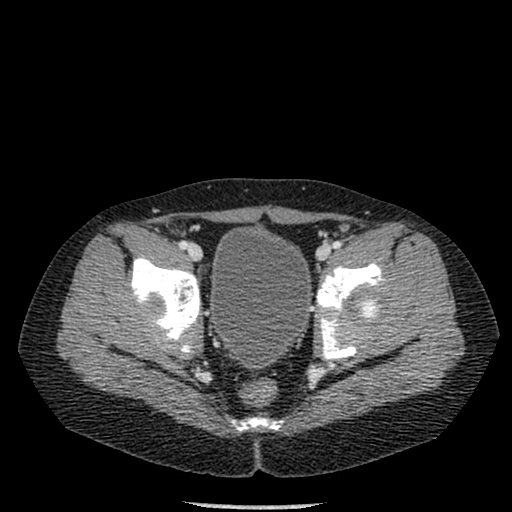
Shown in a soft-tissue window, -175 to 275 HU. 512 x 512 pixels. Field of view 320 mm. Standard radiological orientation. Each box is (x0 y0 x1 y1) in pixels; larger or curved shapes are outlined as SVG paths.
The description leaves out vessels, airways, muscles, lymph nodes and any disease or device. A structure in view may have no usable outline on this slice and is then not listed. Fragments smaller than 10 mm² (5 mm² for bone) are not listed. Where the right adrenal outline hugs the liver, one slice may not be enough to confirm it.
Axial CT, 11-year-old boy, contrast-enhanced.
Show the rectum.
At (238 376 277 408); about 4.0 cm² on this slice.
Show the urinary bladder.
Outline M246 226L268 232L294 247L306 260L311 278L309 311L300 334L280 357L257 368L246 367L229 350L216 329L210 309L212 269L220 239L227 231Z; about 43.9 cm² on this slice.
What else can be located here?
- Skeleton: outline M139 258L147 260L157 267L187 272L195 279L198 289L199 310L195 320L184 328L176 339L167 335L170 328H163L157 323L166 315L167 308L164 298L154 290L150 291L144 297L145 299L139 298L134 293L131 284L133 266Z; (234 420 246 430); (248 418 267 426); (270 420 282 429); outline M370 264H375L380 270V279L374 284L372 285L368 282H365L354 286L341 300V306L338 309L333 306H323L318 302V291L322 287L326 277L328 275H334V270L337 267L355 269L366 267Z; outline M323 319L334 324L332 327L334 330L333 337L335 340V346L339 349L353 346L355 348V352L352 355L337 358H327L324 355V352L322 350L324 343V340L322 338L323 328L321 326Z; (364 304 373 316)
- Outer skin contour: outline M219 178H296L343 186L413 212L459 248L487 294L497 323V336L471 393L438 434L410 449L334 473L310 477H279L266 473L216 477L144 461L80 435L60 420L34 383L20 353L24 318L50 261L82 225L111 206Z